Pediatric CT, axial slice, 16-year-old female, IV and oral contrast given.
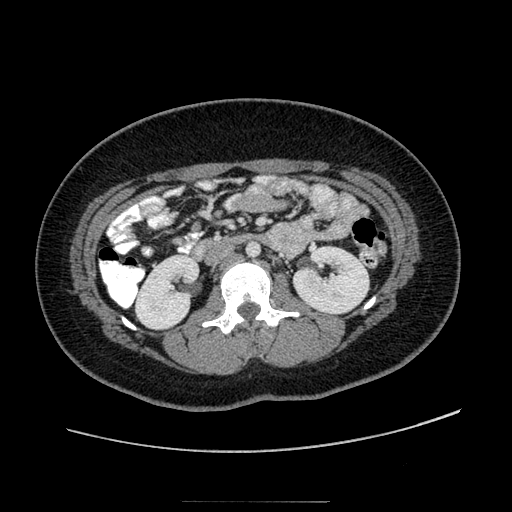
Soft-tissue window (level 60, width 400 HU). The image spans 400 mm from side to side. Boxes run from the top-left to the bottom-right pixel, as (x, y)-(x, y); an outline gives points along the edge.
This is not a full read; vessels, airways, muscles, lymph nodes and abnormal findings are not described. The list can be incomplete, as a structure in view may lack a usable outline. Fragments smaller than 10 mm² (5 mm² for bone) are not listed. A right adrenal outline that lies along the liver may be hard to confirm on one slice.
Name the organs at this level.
Vertebral canal, duodenum, small bowel, large bowel, right kidney and left kidney.
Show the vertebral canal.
Outline (243, 303) (257, 304) (259, 307) (258, 312) (253, 317) (250, 318) (241, 316) (238, 312) (238, 308).
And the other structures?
- Duodenum: outline (204, 239) (209, 239) (211, 241) (211, 245) (202, 259) (198, 261) (192, 256) (191, 253) (196, 244); outline (246, 233) (261, 234) (267, 238) (268, 242) (265, 244) (254, 238) (240, 236) (241, 234)
- Small bowel: outline (183, 185) (185, 187) (179, 195) (170, 196) (165, 199) (165, 203) (177, 214) (174, 223) (162, 228) (152, 228) (147, 224) (145, 219) (140, 219) (131, 225) (131, 229) (139, 241) (136, 247) (122, 253) (112, 245) (107, 237) (106, 229) (117, 215) (144, 198); (141, 245)-(153, 258); outline (201, 231) (203, 231) (202, 235) (194, 243) (191, 250) (188, 253) (182, 253) (178, 251) (176, 249) (176, 244) (171, 241) (173, 238) (178, 236); outline (218, 178) (245, 179) (240, 184) (235, 184) (228, 181) (221, 182) (211, 191) (205, 191) (194, 185) (196, 182); outline (262, 174) (285, 175) (309, 183) (326, 184) (339, 193) (344, 191) (353, 195) (369, 208) (369, 213) (354, 218) (343, 237) (313, 241) (297, 255) (288, 257) (269, 246) (270, 239) (266, 232) (274, 223) (295, 220) (312, 209) (302, 195) (296, 192) (284, 195) (287, 206) (280, 211) (229, 213) (224, 208) (224, 201) (230, 195) (244, 190) (252, 182) (252, 176)
- Large bowel: outline (103, 245) (111, 247) (123, 256) (134, 256) (145, 268) (145, 272) (138, 284) (135, 298) (132, 304) (127, 308) (119, 305) (110, 296) (102, 279) (98, 262) (98, 250); outline (363, 216) (371, 218) (376, 226) (385, 234) (387, 239) (385, 257) (378, 263) (375, 268) (367, 266) (360, 258) (360, 251) (353, 240) (350, 230) (351, 224) (357, 218)
- Right kidney: outline (180, 254) (193, 259) (199, 268) (194, 283) (180, 283) (177, 286) (178, 290) (189, 295) (189, 308) (182, 319) (172, 327) (153, 329) (144, 325) (137, 317) (135, 312) (136, 298) (150, 272) (163, 260)
- Left kidney: outline (321, 246) (334, 246) (349, 252) (362, 263) (367, 271) (369, 288) (366, 295) (355, 307) (344, 313) (329, 314) (313, 308) (298, 295) (294, 286) (293, 276) (299, 269) (318, 267) (310, 254)
- Bone: (122, 317)-(135, 329); outline (237, 263) (253, 264) (266, 274) (270, 281) (269, 304) (273, 309) (298, 312) (299, 315) (289, 315) (280, 318) (276, 325) (269, 325) (264, 320) (256, 319) (261, 309) (259, 305) (248, 302) (237, 307) (236, 311) (243, 320) (228, 332) (224, 333) (216, 325) (204, 327) (202, 324) (205, 321) (214, 320) (223, 313) (226, 303) (222, 295) (221, 280) (224, 274); (364, 297)-(375, 309)
- Body surface (skin): outline (228, 98) (294, 100) (360, 118) (406, 147) (439, 186) (459, 240) (457, 295) (447, 320) (434, 339) (400, 368) (319, 399) (258, 401) (223, 411) (180, 411) (148, 403) (98, 381) (78, 367) (56, 341) (40, 305) (35, 264) (44, 214) (65, 176) (96, 144) (137, 120) (180, 106)